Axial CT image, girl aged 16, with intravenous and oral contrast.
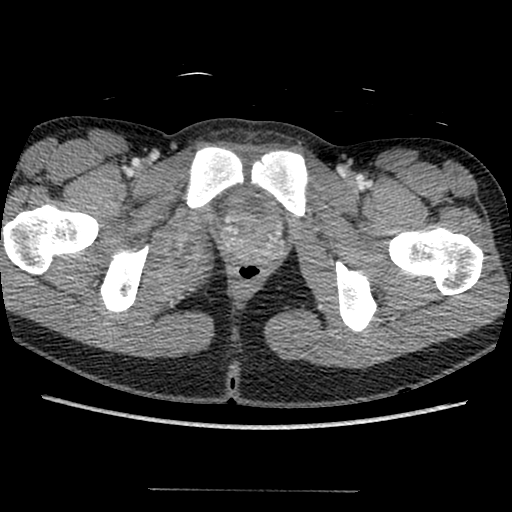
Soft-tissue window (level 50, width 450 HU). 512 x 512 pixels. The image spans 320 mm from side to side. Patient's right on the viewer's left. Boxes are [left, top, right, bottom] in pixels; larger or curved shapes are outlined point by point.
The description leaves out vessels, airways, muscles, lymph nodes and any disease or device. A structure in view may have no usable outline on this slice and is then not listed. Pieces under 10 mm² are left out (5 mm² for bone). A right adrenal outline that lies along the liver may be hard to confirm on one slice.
Anatomy:
[{"structure": "right proximal femur", "location": ["outline 45,205 62,212 81,213 92,217 97,223 97,233 87,246 74,251 52,253 51,262 45,271 30,273 10,259 4,244 3,229 19,214"]},
{"structure": "urinary bladder", "location": ["[229, 189, 278, 232]"]},
{"structure": "rectum", "location": ["[234, 259, 264, 295]"]},
{"structure": "left proximal femur", "location": ["outline 437,229 462,234 481,251 481,268 477,279 459,293 442,293 434,277 405,269 396,264 390,256 390,242 397,235 422,234"]},
{"structure": "other bones", "location": ["[101, 246, 148, 312]", "[187, 147, 243, 208]", "[252, 151, 307, 216]", "[335, 261, 376, 331]"]},
{"structure": "skin surface", "location": ["outline 65,116 111,118 165,132 214,118 269,120 298,126 335,144 385,138 434,138 463,148 493,176 510,214 510,298 493,346 481,357 443,377 388,397 351,405 299,408 251,407 228,401 182,403 153,399 103,385 31,351 15,338 1,298 1,213 16,166 30,136 44,122"]}]